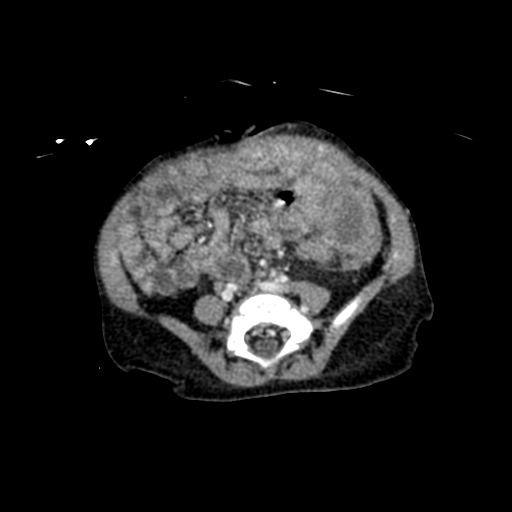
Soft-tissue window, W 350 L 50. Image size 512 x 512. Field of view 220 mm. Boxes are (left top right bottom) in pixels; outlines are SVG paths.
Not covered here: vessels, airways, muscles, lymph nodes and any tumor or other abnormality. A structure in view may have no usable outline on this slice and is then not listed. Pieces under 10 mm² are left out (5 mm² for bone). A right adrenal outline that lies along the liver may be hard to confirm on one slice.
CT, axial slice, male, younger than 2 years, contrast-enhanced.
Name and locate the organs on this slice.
| Structure | Location |
|---|---|
| Large intestine | outline M127 210L132 213L137 223L136 246L141 255L143 268L152 277L154 282L155 288L152 295L145 293L140 288L128 271L120 255L117 241V229Z; outline M364 193H368L374 201L382 232V243L379 251L369 264L354 270H335L308 263L297 256L296 247L304 238L323 231H332L344 244L356 246L361 241L365 231L364 208L357 199Z |
| Small intestine | outline M267 136H285L311 148L358 176L369 191L343 200L333 229H315L296 242L285 240L279 249H267L263 234L246 231L245 238L239 243V251L251 271L246 284L219 280L205 272L192 287L182 288L171 295L159 293L153 275L143 263L138 247L139 223L128 207L130 201L151 177L173 163L220 155L244 142Z with a hole M227 185L242 189H271L275 198L268 205V213L264 217L249 224L237 218L232 227L228 210L218 207L214 201L216 193Z with a hole M196 198L209 200L206 214L214 222V233L206 244L194 240L203 231L200 222L187 226L180 216L172 213L177 204Z |
| Spleen | outline M348 199L356 200L360 204L363 214V232L360 239L355 244L346 243L338 236L336 232L340 212L345 201Z |
| Bones | outline M260 294H271L284 299L291 309H295L311 325L308 336L297 343V348L280 356L278 355L291 336L290 331L285 326L270 321H260L247 329L243 335L246 349L254 356L269 362L265 366L253 359L237 355L234 350L228 348V340L232 333V322L236 316L241 314V305L251 297Z; (334 301 356 325) |
| Skin surface | outline M290 119L318 125L348 143L395 190L413 218L431 296V310L409 366L394 377L354 389L237 401H201L186 397L153 376L118 365L104 342L93 270L96 234L111 202L144 164L169 147L220 130L248 129Z |